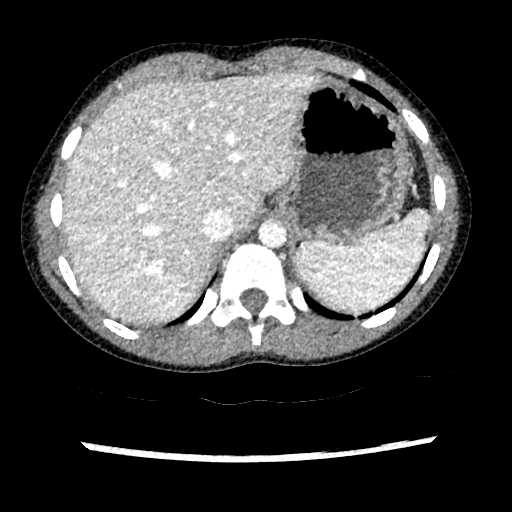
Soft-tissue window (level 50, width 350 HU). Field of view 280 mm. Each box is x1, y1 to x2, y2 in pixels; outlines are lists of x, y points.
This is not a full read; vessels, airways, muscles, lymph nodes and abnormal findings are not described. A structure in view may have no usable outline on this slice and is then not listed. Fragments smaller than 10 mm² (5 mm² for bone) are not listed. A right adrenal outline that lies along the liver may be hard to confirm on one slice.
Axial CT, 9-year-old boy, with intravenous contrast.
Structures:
| Organ or tissue | Where |
|---|---|
| Liver | outline [288, 72, 312, 74, 316, 78, 306, 89, 299, 106, 291, 173, 266, 196, 258, 215, 219, 249, 198, 298, 177, 318, 153, 326, 128, 325, 102, 311, 76, 277, 64, 224, 66, 175, 76, 148, 93, 121, 118, 97, 149, 83] |
| Spinal canal | outline [249, 287, 262, 288, 268, 294, 267, 302, 258, 311, 251, 311, 245, 308, 240, 302, 239, 296, 241, 291] |
| Stomach | outline [319, 79, 336, 82, 391, 114, 403, 127, 411, 153, 407, 191, 398, 211, 382, 225, 348, 239, 297, 239, 287, 218, 273, 201, 274, 195, 294, 173, 300, 112, 308, 90] |
| Spleen | outline [417, 207, 424, 208, 429, 214, 427, 235, 415, 269, 396, 294, 369, 311, 347, 313, 333, 309, 310, 292, 296, 264, 296, 251, 301, 241, 357, 240, 397, 221] |
| Left lung | x1=312 y1=303 x2=333 y2=315; outline [360, 86, 369, 87, 373, 89, 384, 99, 384, 102, 367, 93] |
| Skeleton | x1=50 y1=194 x2=62 y2=225; outline [61, 256, 66, 260, 74, 274, 76, 286, 79, 292, 78, 294, 74, 293, 70, 289, 59, 270, 58, 260]; outline [78, 127, 81, 129, 80, 138, 71, 155, 65, 159, 62, 157, 61, 154, 63, 144, 70, 132]; outline [105, 319, 110, 319, 120, 323, 128, 329, 135, 332, 137, 334, 137, 337, 133, 339, 128, 339, 118, 335, 104, 324]; outline [248, 244, 267, 248, 279, 260, 285, 298, 293, 312, 293, 321, 285, 324, 273, 315, 261, 318, 259, 313, 269, 297, 263, 289, 248, 287, 238, 298, 251, 316, 248, 319, 239, 315, 224, 326, 217, 325, 211, 318, 216, 309, 214, 307, 203, 319, 189, 325, 188, 321, 200, 308, 209, 289, 216, 294, 215, 306, 218, 306, 225, 265, 239, 247]; x1=250 y1=324 x2=263 y2=344; x1=291 y1=287 x2=306 y2=310; x1=353 y1=69 x2=364 y2=79; outline [390, 308, 394, 308, 395, 313, 385, 323, 375, 327, 365, 327, 362, 325, 362, 323, 366, 320]; outline [405, 109, 414, 114, 425, 127, 428, 134, 426, 142, 421, 140, 408, 125, 402, 113, 402, 111]; outline [435, 244, 438, 245, 440, 249, 438, 258, 430, 274, 423, 282, 421, 282, 420, 277, 423, 273, 426, 259, 430, 250]; outline [437, 175, 442, 179, 446, 191, 445, 202, 442, 209, 438, 209, 434, 199, 433, 181] |
| Outer skin contour | outline [281, 38, 330, 40, 365, 52, 389, 69, 434, 115, 461, 163, 471, 199, 467, 241, 447, 286, 430, 309, 400, 334, 364, 353, 323, 365, 252, 363, 220, 371, 185, 373, 132, 363, 91, 344, 69, 327, 48, 304, 36, 287, 22, 252, 20, 222, 24, 195, 34, 168, 56, 129, 84, 89, 108, 66, 128, 54, 177, 42, 235, 45] |